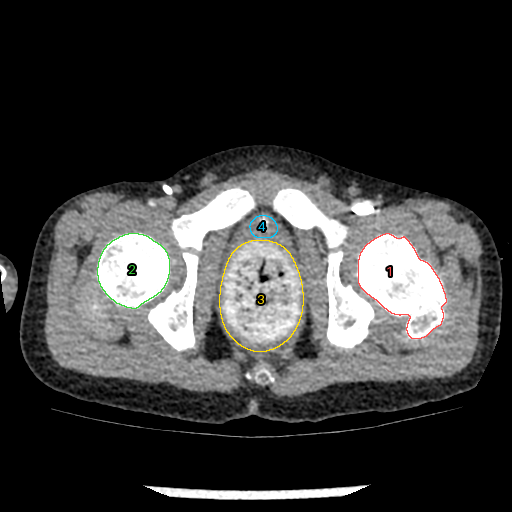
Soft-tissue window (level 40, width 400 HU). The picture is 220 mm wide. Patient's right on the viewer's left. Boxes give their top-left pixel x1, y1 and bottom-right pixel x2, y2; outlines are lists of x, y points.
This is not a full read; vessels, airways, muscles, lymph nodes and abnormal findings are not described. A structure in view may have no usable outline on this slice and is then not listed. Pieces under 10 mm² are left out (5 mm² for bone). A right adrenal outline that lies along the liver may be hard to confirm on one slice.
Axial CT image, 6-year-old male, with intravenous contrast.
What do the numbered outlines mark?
1: upper left femur
2: upper right femur
3: rectum
4: prostate gland
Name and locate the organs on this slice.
- Rectum: outline [251, 240, 269, 240, 283, 246, 293, 258, 302, 284, 302, 312, 295, 330, 282, 344, 266, 351, 253, 351, 238, 344, 226, 331, 219, 307, 220, 285, 228, 258, 238, 246]
- Prostate gland: x1=249 y1=215 x2=277 y2=237
- Upper right femur: outline [128, 233, 148, 236, 165, 249, 169, 258, 169, 274, 164, 287, 136, 308, 126, 307, 111, 299, 100, 286, 97, 275, 98, 261, 103, 249, 112, 240]
- Upper left femur: outline [385, 233, 397, 238, 404, 236, 418, 257, 431, 266, 442, 285, 446, 302, 441, 307, 441, 324, 424, 337, 411, 338, 406, 330, 410, 317, 407, 314, 391, 313, 358, 283, 360, 252, 367, 243]
- Remaining bones: outline [184, 252, 193, 254, 198, 258, 196, 286, 192, 303, 194, 344, 192, 347, 177, 350, 154, 327, 148, 319, 148, 314, 158, 304, 164, 302, 172, 292, 177, 293, 183, 287, 187, 275, 186, 263, 182, 255]; outline [233, 188, 248, 192, 253, 199, 253, 207, 232, 224, 207, 231, 202, 238, 199, 250, 191, 246, 180, 246, 172, 229, 174, 220, 200, 210, 222, 192]; outline [288, 188, 299, 190, 328, 219, 336, 221, 346, 229, 345, 236, 337, 246, 329, 247, 324, 232, 317, 225, 308, 229, 299, 228, 293, 225, 275, 209, 273, 202, 278, 192]; outline [338, 251, 342, 252, 338, 270, 341, 284, 344, 287, 350, 285, 372, 307, 374, 312, 374, 316, 368, 324, 366, 336, 350, 348, 337, 346, 331, 343, 327, 337, 329, 317, 326, 283, 329, 265, 328, 256]
- Body surface (skin): outline [259, 144, 303, 150, 370, 176, 442, 196, 470, 210, 485, 225, 501, 266, 501, 317, 495, 343, 477, 380, 452, 397, 403, 411, 369, 412, 314, 423, 244, 418, 207, 425, 83, 401, 57, 391, 38, 378, 22, 351, 17, 309, 1, 295, 1, 260, 14, 266, 26, 263, 47, 220, 65, 202, 79, 194, 118, 182, 162, 178, 217, 152]